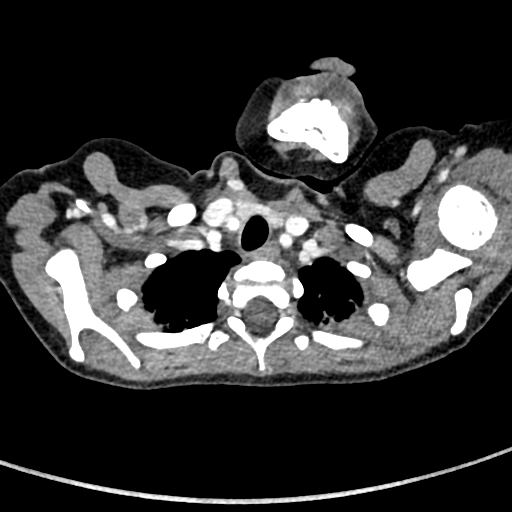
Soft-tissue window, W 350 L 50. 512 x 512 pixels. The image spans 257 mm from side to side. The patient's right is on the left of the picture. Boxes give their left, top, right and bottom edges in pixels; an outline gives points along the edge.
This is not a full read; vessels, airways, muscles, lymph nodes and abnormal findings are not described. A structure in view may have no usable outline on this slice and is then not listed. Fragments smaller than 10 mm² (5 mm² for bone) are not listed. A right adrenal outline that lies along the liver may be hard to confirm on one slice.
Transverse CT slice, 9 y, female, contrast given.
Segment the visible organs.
[{"structure": "spinal canal", "location": ["outline (256, 294) (265, 295) (272, 302) (276, 309) (276, 316) (273, 323) (268, 329) (262, 332) (254, 332) (251, 330) (243, 316) (243, 310) (246, 303)"]},
{"structure": "right lung", "location": ["outline (203, 250) (214, 254) (230, 252) (238, 260) (227, 268) (217, 286) (215, 296) (209, 301) (214, 308) (213, 318) (196, 325) (184, 325) (176, 331) (172, 321) (163, 321) (157, 315) (158, 308) (145, 300) (145, 288) (161, 266) (187, 252)"]},
{"structure": "left lung", "location": ["outline (319, 260) (330, 260) (348, 272) (359, 289) (358, 299) (348, 297) (345, 300) (347, 304) (351, 305) (351, 308) (343, 316) (338, 317) (335, 311) (329, 313) (323, 309) (319, 313) (320, 317) (313, 319) (307, 317) (300, 307) (300, 302) (306, 292) (300, 273) (303, 269) (313, 266)"]},
{"structure": "esophagus", "location": ["outline (271, 241) (279, 244) (280, 257) (278, 259) (254, 259) (250, 257) (250, 255) (253, 252)"]},
{"structure": "bones", "location": ["outline (62, 250) (71, 250) (77, 257) (87, 300) (92, 312) (120, 337) (139, 361) (138, 367) (136, 368) (111, 340) (90, 327) (82, 328) (77, 336) (84, 355) (83, 359) (79, 361) (70, 355) (72, 340) (63, 307) (63, 292) (59, 282) (45, 270) (48, 261)", "left=117, top=288, right=136, bottom=310", "outline (205, 324) (212, 325) (208, 335) (203, 341) (183, 346) (155, 348) (145, 345) (137, 338) (138, 334) (144, 332) (161, 332) (174, 334)", "left=145, top=253, right=166, bottom=267", "outline (184, 203) (191, 204) (194, 207) (195, 215) (190, 221) (183, 225) (171, 225) (167, 219) (168, 214) (174, 207)", "left=208, top=331, right=228, bottom=350", "left=218, top=283, right=229, bottom=303", "outline (230, 316) (236, 317) (242, 321) (245, 327) (245, 332) (255, 343) (259, 339) (266, 339) (275, 330) (276, 324) (282, 317) (290, 317) (293, 320) (293, 324) (287, 331) (275, 338) (265, 347) (263, 353) (264, 368) (260, 369) (258, 356) (254, 348) (228, 324) (227, 319)", "outline (239, 285) (277, 285) (287, 293) (289, 297) (288, 304) (284, 308) (280, 308) (266, 296) (258, 294) (250, 298) (243, 306) (236, 307) (232, 303) (232, 296)", "outline (255, 261) (271, 262) (279, 266) (284, 273) (283, 278) (280, 281) (272, 279) (263, 283) (248, 278) (240, 281) (235, 279) (234, 275) (239, 269)", "outline (315, 98) (320, 101) (328, 100) (332, 106) (335, 106) (340, 119) (347, 127) (348, 151) (342, 162) (331, 160) (304, 141) (283, 141) (276, 139) (268, 132) (268, 125) (284, 111) (301, 100) (308, 103)", "left=292, top=278, right=303, bottom=297", "left=295, top=336, right=308, bottom=349", "outline (316, 331) (322, 331) (337, 336) (356, 339) (359, 340) (361, 344) (356, 347) (334, 349) (316, 341) (313, 335) (313, 333)", "outline (349, 224) (354, 224) (365, 228) (372, 236) (371, 244) (366, 246) (354, 240) (346, 231) (346, 226)", "left=347, top=261, right=370, bottom=277", "left=368, top=303, right=388, bottom=325", "outline (437, 249) (442, 249) (444, 251) (467, 258) (471, 263) (452, 272) (434, 285) (423, 290) (418, 290) (412, 285) (407, 277) (408, 267) (414, 261) (423, 260) (430, 257)", "outline (457, 185) (467, 186) (482, 195) (491, 206) (497, 219) (491, 236) (474, 249) (466, 249) (455, 245) (447, 239) (439, 227) (438, 209) (440, 202) (447, 191)", "outline (464, 288) (467, 288) (471, 292) (471, 302) (463, 329) (458, 333) (453, 334) (451, 332) (451, 328) (456, 320) (456, 306) (454, 297) (456, 292)"]},
{"structure": "skin surface", "location": ["outline (327, 60) (338, 60) (348, 66) (371, 116) (384, 130) (413, 126) (449, 130) (510, 116) (510, 299) (457, 351) (407, 373) (367, 383) (129, 389) (86, 379) (56, 361) (1, 289) (1, 181) (23, 170) (59, 160) (100, 138) (125, 140) (174, 164) (200, 168) (232, 144) (240, 114) (262, 83) (303, 72)"]}]